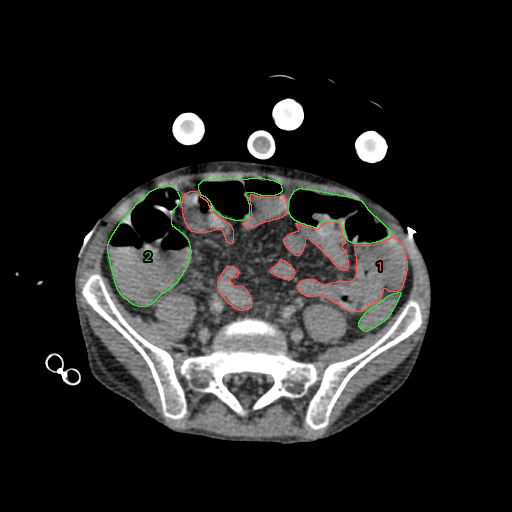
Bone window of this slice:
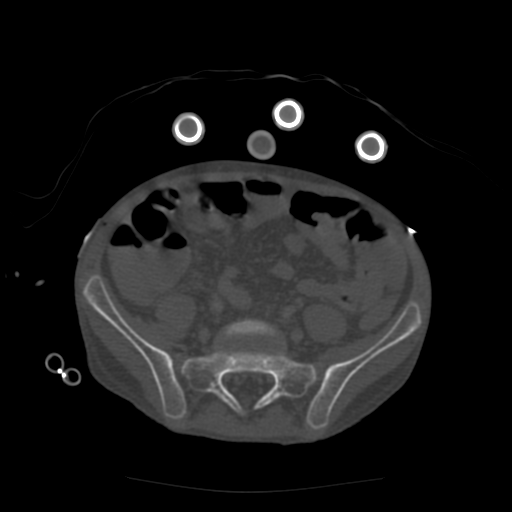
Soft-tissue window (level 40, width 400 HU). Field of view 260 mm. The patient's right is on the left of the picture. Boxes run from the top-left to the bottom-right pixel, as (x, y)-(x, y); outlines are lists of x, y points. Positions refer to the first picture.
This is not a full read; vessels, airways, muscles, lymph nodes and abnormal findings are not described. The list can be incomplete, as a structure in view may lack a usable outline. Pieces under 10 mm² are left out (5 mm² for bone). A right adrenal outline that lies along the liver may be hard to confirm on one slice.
Pediatric CT, axial slice, male aged 6, contrast-enhanced.
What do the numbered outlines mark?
1: small intestine
2: large intestine
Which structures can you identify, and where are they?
Small intestine at outline (189, 191) (197, 191) (200, 196) (208, 202) (213, 212) (231, 225) (233, 229) (232, 243) (226, 241) (221, 229) (215, 229) (206, 232) (195, 232) (191, 231) (187, 227) (182, 214) (181, 202) (184, 194); outline (227, 266) (233, 266) (238, 270) (238, 275) (236, 277) (231, 278) (230, 281) (233, 285) (243, 286) (247, 290) (252, 302) (250, 308) (244, 310) (234, 308) (224, 299) (218, 291) (218, 279) (223, 270); (242, 194)-(287, 228); (270, 259)-(295, 280); outline (326, 222) (337, 222) (341, 226) (342, 235) (345, 241) (342, 247) (346, 252) (348, 260) (348, 268) (346, 270) (342, 270) (336, 266) (308, 238) (305, 239) (305, 245) (299, 255) (295, 255) (291, 252) (283, 242) (283, 239) (287, 235) (298, 230) (295, 223) (317, 229); outline (391, 236) (401, 243) (406, 255) (407, 270) (400, 290) (389, 291) (384, 288) (380, 299) (362, 311) (349, 311) (326, 297) (306, 296) (298, 290) (298, 283) (305, 279) (314, 279) (322, 284) (352, 280) (356, 274) (354, 246) (377, 244). Large intestine at outline (162, 186) (173, 186) (180, 196) (171, 214) (171, 223) (187, 237) (190, 258) (171, 288) (151, 304) (137, 306) (116, 288) (107, 244) (134, 205) (149, 191); (198, 178)-(282, 220); outline (298, 188) (357, 198) (389, 229) (390, 234) (386, 238) (372, 243) (353, 243) (346, 239) (343, 227) (338, 221) (324, 221) (317, 227) (300, 223) (294, 220) (288, 212) (289, 198); outline (397, 292) (401, 293) (400, 296) (391, 313) (384, 321) (367, 331) (362, 330) (358, 326) (360, 318) (366, 311) (388, 295). Bones: outline (93, 275) (101, 279) (109, 298) (126, 323) (138, 335) (170, 356) (176, 380) (183, 393) (185, 412) (181, 417) (174, 418) (165, 414) (158, 387) (144, 357) (86, 299) (83, 289); outline (216, 352) (264, 353) (274, 356) (281, 354) (299, 364) (312, 365) (316, 373) (315, 383) (300, 397) (292, 399) (288, 395) (280, 395) (266, 405) (254, 408) (258, 400) (272, 388) (274, 378) (268, 373) (248, 370) (224, 374) (221, 382) (245, 411) (242, 415) (211, 391) (203, 394) (195, 393) (190, 389) (192, 386) (186, 381) (181, 370) (187, 359) (210, 356); (226, 320)-(272, 334); outline (411, 299) (415, 300) (419, 308) (421, 323) (418, 327) (408, 336) (381, 351) (359, 368) (346, 382) (334, 402) (326, 417) (326, 424) (322, 427) (313, 428) (307, 422) (308, 410) (320, 388) (326, 369) (332, 364) (349, 360) (376, 346) (396, 322). Skin surface at outline (224, 161) (245, 162) (252, 166) (262, 164) (277, 169) (288, 167) (339, 185) (401, 222) (411, 232) (425, 262) (430, 285) (429, 317) (409, 375) (376, 408) (327, 437) (306, 442) (273, 443) (223, 440) (175, 431) (107, 388) (88, 367) (75, 295) (76, 267) (86, 236) (118, 202) (161, 176) (195, 163).